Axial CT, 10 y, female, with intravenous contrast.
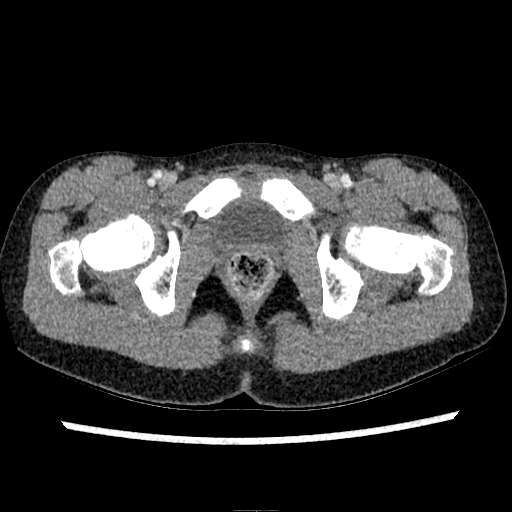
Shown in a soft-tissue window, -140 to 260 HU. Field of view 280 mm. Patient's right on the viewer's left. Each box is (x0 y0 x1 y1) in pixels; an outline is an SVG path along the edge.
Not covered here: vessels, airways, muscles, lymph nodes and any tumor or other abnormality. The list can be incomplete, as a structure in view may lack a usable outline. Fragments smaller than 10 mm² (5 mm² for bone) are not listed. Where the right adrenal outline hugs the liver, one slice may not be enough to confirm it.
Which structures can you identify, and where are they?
| Label | Position |
|---|---|
| Bladder | outline M241 197L255 198L274 208L283 217L289 226V237L283 248L277 249L260 245H222L214 239L212 224L216 216L229 203Z |
| Rectum | (225 249 275 299) |
| Upper right femur | outline M129 214L141 217L152 230L154 247L149 258L136 265L111 271H98L81 261L77 267L79 292H61L50 276L51 259L48 250L68 238H81Z |
| Upper left femur | outline M353 224H373L403 233L426 234L445 243L454 252L451 256V276L447 285L435 295H425L418 291L424 277L416 265L410 271L393 273L376 269L355 259L344 248L346 233Z |
| Remaining bones | outline M171 231L174 232L180 246V259L174 285L175 305L172 311L159 316L144 303L141 292L135 283V279L157 256H163L167 253L169 247L168 233Z; outline M218 178L232 179L241 190L239 196L230 200L216 214L208 218H203L193 209L187 211L184 210L186 208V205L192 198L212 181Z; (242 340 250 349); (260 178 313 220); outline M325 235L329 237V252L331 256L336 260L341 258L351 266L359 273L363 282L352 310L339 319L327 316L322 310L323 294L316 255Z |
| Body surface (skin) | outline M242 142L278 144L334 157L408 154L433 160L458 174L475 193L485 211L507 281V304L493 336L477 349L389 393L347 405L301 411L276 409L243 398L201 406L141 403L53 373L20 349L1 298V237L24 193L42 173L63 160L91 152L176 156Z |